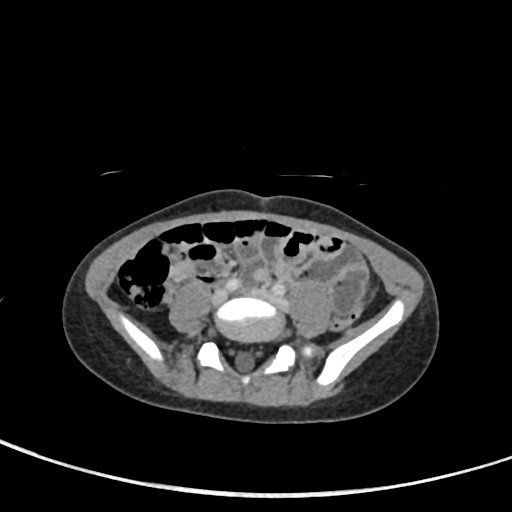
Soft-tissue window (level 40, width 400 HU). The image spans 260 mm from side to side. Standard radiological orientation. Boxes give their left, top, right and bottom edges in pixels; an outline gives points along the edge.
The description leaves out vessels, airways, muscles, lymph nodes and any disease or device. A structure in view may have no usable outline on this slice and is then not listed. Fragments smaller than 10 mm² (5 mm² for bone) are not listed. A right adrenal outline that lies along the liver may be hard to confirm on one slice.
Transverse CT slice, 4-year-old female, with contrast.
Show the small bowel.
Outline (248, 217) (271, 218) (301, 230) (344, 238) (360, 254) (369, 272) (365, 292) (353, 311) (345, 317) (336, 316) (327, 290) (319, 283) (291, 285) (270, 276) (255, 288) (242, 290) (240, 263) (230, 247) (221, 250) (229, 273) (224, 285) (212, 295) (205, 295) (194, 285) (177, 291) (168, 288) (172, 255) (159, 236) (161, 232) (181, 224).
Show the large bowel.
Outline (151, 238) (159, 238) (169, 252) (170, 268) (166, 288) (172, 294) (169, 304) (154, 312) (141, 309) (133, 303) (122, 291) (116, 278) (118, 268); outline (361, 298) (365, 301) (365, 304) (357, 319) (347, 329) (333, 331) (330, 328) (331, 319) (334, 317) (342, 319) (352, 314) (356, 310) (358, 302).
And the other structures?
- Bone: outline (122, 318) (125, 318) (129, 321) (154, 343) (159, 352) (160, 358) (152, 357) (130, 335) (124, 325); left=198, top=342, right=222, bottom=370; left=218, top=298, right=274, bottom=320; outline (284, 345) (289, 346) (293, 350) (293, 363) (289, 365) (286, 370) (266, 373) (266, 369) (272, 364) (278, 350); left=304, top=347, right=311, bottom=355; outline (397, 301) (399, 301) (403, 307) (399, 321) (379, 333) (362, 346) (347, 361) (335, 379) (326, 384) (320, 383) (318, 378) (324, 369) (329, 355) (338, 347) (353, 340) (375, 325)
- Body surface (skin): outline (223, 189) (297, 196) (321, 202) (397, 243) (421, 262) (437, 298) (439, 333) (433, 357) (411, 389) (383, 409) (350, 420) (263, 424) (207, 417) (142, 403) (110, 387) (81, 363) (68, 343) (62, 319) (66, 288) (81, 260) (103, 239) (128, 224) (191, 196)